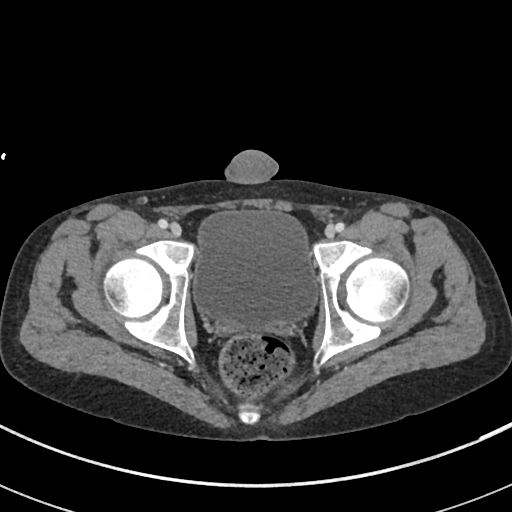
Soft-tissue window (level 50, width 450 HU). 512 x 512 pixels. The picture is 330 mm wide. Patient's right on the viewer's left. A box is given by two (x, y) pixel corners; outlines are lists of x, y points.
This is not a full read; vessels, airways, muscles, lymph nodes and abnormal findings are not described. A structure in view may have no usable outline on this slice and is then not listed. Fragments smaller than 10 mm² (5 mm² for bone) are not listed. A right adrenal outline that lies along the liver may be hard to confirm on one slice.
Axial CT, male aged 5, contrast given.
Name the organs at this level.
Urinary bladder, rectum, right femoral head and left femoral head.
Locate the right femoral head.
Outline (127, 259) (139, 259) (147, 262) (155, 269) (161, 280) (161, 294) (158, 302) (151, 310) (138, 316) (128, 316) (118, 312) (109, 302) (105, 292) (105, 279) (109, 270) (118, 262).
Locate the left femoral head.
Outline (373, 258) (385, 259) (397, 264) (404, 271) (409, 285) (405, 303) (395, 316) (385, 321) (373, 321) (360, 316) (352, 310) (347, 301) (346, 283) (350, 274) (359, 264).
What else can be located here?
- Urinary bladder: outline (228, 210) (281, 212) (302, 225) (317, 283) (317, 299) (308, 314) (289, 323) (246, 328) (215, 319) (196, 305) (193, 281) (199, 254) (198, 229) (208, 216)
- Rectum: outline (246, 331) (268, 334) (281, 340) (290, 347) (295, 359) (293, 369) (286, 377) (254, 399) (242, 397) (230, 390) (219, 371) (220, 352) (225, 342) (235, 334)
- Other bones: outline (159, 241) (180, 242) (193, 247) (191, 259) (186, 267) (187, 286) (183, 316) (185, 339) (195, 358) (191, 362) (178, 353) (136, 337) (125, 326) (127, 321) (150, 320) (170, 302) (172, 283) (169, 274) (156, 261) (136, 251); (241, 412)-(257, 423); outline (343, 241) (367, 247) (371, 251) (354, 260) (339, 275) (336, 288) (337, 305) (340, 310) (348, 313) (355, 320) (377, 326) (380, 331) (377, 337) (338, 352) (319, 365) (315, 359) (318, 355) (317, 349) (324, 338) (325, 305) (320, 279) (322, 271) (316, 259) (314, 247) (318, 244)
- Outer skin contour: outline (248, 150) (269, 156) (279, 173) (290, 180) (400, 196) (443, 210) (462, 222) (485, 250) (510, 302) (510, 367) (490, 383) (458, 399) (368, 431) (292, 443) (230, 443) (167, 437) (78, 411) (31, 390) (1, 365) (1, 295) (21, 246) (36, 228) (64, 210) (97, 198) (212, 180) (219, 177) (238, 154)